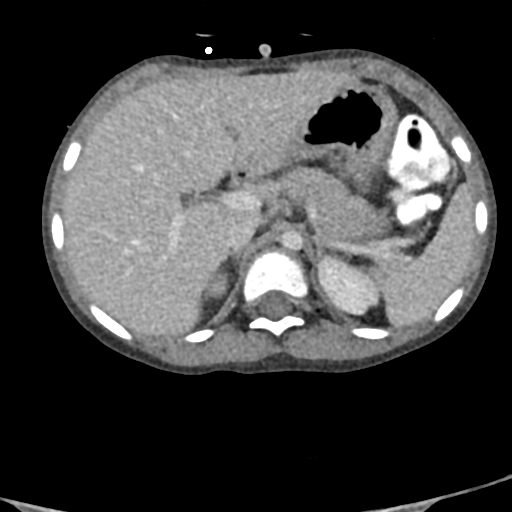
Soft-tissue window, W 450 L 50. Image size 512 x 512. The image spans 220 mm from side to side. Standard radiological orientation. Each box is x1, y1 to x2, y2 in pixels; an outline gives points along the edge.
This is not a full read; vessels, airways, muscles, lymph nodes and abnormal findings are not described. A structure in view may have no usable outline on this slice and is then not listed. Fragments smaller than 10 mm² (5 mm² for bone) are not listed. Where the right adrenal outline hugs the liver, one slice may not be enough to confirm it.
Axial CT image, 4 y, girl, contrast given.
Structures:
| Organ or tissue | Where |
|---|---|
| Vertebral canal | x1=258 y1=292 x2=291 y2=320 |
| Liver | outline [326, 70, 344, 71, 353, 79, 328, 95, 310, 112, 291, 150, 289, 163, 281, 169, 262, 174, 250, 161, 239, 159, 214, 187, 213, 198, 224, 208, 256, 207, 259, 219, 250, 238, 210, 275, 201, 297, 199, 320, 192, 328, 169, 336, 144, 335, 108, 314, 84, 293, 68, 259, 64, 191, 92, 127, 109, 109, 142, 86, 162, 80] |
| Spleen | outline [464, 182, 469, 188, 474, 215, 474, 240, 465, 273, 432, 314, 412, 324, 393, 325, 387, 315, 384, 289, 396, 272, 414, 261, 429, 246, 456, 190] |
| Stomach | outline [355, 81, 386, 92, 398, 110, 397, 127, 381, 182, 370, 195, 354, 189, 347, 170, 346, 153, 339, 146, 318, 158, 292, 160, 293, 151, 314, 109] |
| Pancreas | outline [300, 167, 320, 169, 343, 183, 386, 217, 389, 233, 359, 241, 336, 239, 321, 227, 314, 208, 308, 201, 285, 194, 271, 197, 254, 192, 254, 184, 268, 178, 285, 176]; x1=369 y1=262 x2=401 y2=286 |
| Duodenum | x1=226 y1=162 x2=259 y2=190 |
| Large bowel | outline [411, 114, 423, 116, 434, 129, 449, 154, 450, 176, 439, 208, 429, 213, 419, 225, 406, 227, 396, 220, 385, 198, 391, 181, 386, 167, 398, 126, 405, 116] |
| Right adrenal | x1=233 y1=246 x2=243 y2=265 |
| Left adrenal | x1=316 y1=245 x2=325 y2=263 |
| Right kidney | x1=206 y1=268 x2=229 y2=299 |
| Left kidney | outline [328, 254, 336, 256, 367, 274, 378, 286, 379, 300, 366, 313, 352, 315, 342, 311, 334, 305, 320, 286, 318, 267, 322, 259] |
| Bone | x1=52 y1=214 x2=63 y2=248; x1=63 y1=142 x2=80 y2=170; outline [93, 305, 118, 323, 129, 334, 130, 337, 128, 339, 121, 337, 99, 322, 92, 313, 91, 307]; x1=186 y1=330 x2=212 y2=342; x1=244 y1=252 x2=306 y2=300; x1=250 y1=316 x2=303 y2=334; x1=353 y1=328 x2=387 y2=338; x1=435 y1=289 x2=462 y2=320; x1=452 y1=137 x2=470 y2=161; x1=475 y1=202 x2=487 y2=232 |
| Body surface (skin) | outline [330, 48, 369, 50, 412, 68, 447, 101, 473, 137, 493, 186, 497, 229, 489, 270, 469, 310, 446, 333, 422, 347, 376, 365, 339, 373, 306, 370, 174, 373, 127, 357, 85, 329, 66, 306, 48, 267, 42, 241, 42, 198, 50, 165, 68, 127, 96, 91, 119, 72, 154, 56, 175, 54, 203, 60, 256, 59] |